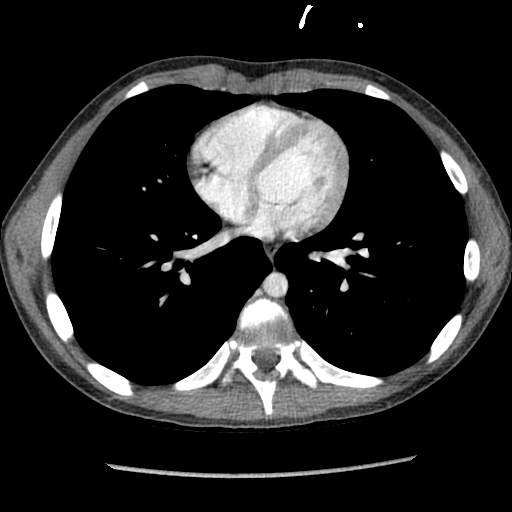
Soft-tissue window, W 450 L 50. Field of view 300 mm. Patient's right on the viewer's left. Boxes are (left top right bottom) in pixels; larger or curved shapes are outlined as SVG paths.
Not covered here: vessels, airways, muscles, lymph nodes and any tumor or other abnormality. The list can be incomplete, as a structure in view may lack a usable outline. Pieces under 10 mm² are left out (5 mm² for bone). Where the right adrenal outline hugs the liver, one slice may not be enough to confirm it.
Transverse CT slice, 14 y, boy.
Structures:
The spinal canal is at outline M263 348H270L274 350L279 356L278 363L268 371H264L258 368L252 360L254 352L256 350Z. Right lung at outline M175 85L236 96L246 94L252 101L212 119L199 128L187 144L185 170L189 183L200 200L217 215L220 225L204 241L192 247L173 249L170 258L163 261L159 269L168 272L176 262L192 264L245 236L260 242L271 270L241 306L231 334L200 367L170 383H138L90 356L76 338L74 326L54 283L52 252L66 185L95 131L114 109L127 100L157 88Z with a hole M150 259L158 261L149 268H138Z with a hole M182 266L192 278L189 286L177 278L175 271Z with a hole M166 291L170 295L158 308L157 299Z. Left lung: outline M315 90L353 92L384 100L403 111L435 149L463 206L467 240L461 264L463 293L457 308L416 361L386 375H369L339 367L325 359L298 332L286 303L290 283L275 262L277 252L285 244H297L324 230L335 218L348 189L350 154L339 131L307 109L276 100L281 94H305Z with a hole M357 231L366 234L362 242L350 239Z with a hole M346 245L356 249L366 247L370 251L367 259L351 256L347 261L355 270L377 275V280L355 272L347 274L326 260L312 262L306 255L310 249H333Z with a hole M343 277L348 280L350 288L342 293L339 284Z. The heart is at outline M252 103L273 104L313 115L330 126L345 145L348 175L341 203L323 228L303 239H264L234 227L200 197L190 182L189 152L193 142L221 117Z. Esophagus: (265 242 277 255). Bones at outline M58 196L60 197L61 203L59 217L53 239V245L50 252L44 256L41 250V234L43 223L52 202Z; outline M50 294L55 295L61 301L72 327L70 335L64 340L60 337L54 328L48 313L46 302Z; outline M91 364L100 365L123 377L127 381L131 393L129 395H122L100 383L88 369V367Z; (128 82 147 96); outline M232 340L239 346L245 348L254 347L251 350L250 358L256 366V369L252 372V375L262 382L267 381L275 383L271 401V413H266L259 392L242 370L234 365L240 356V351L237 347L229 349V355L223 367L212 381L189 390L179 389L177 387L176 384L179 381L205 366L226 342L229 343Z; outline M260 299H266L278 305L282 309L285 316L279 314L274 316L272 319H266L264 321H260L257 324L253 323L242 326L241 319L244 309Z; outline M297 341L300 343L303 341L320 358L332 366L354 374L375 378L379 382L369 387L358 388L322 381L316 377L315 386L313 387L298 378L290 368L282 375L276 369L281 359L280 351L283 346H289Z with a hole M297 346L300 347L302 359L311 367L314 372L313 374L303 369L294 359L291 353Z; (366 85 387 98); outline M455 316H459L461 318L460 326L455 337L438 357L430 361L429 359L432 353V344L443 328Z; outline M443 152L447 154L462 171L467 184V189L465 191L461 192L458 190L450 178L442 160Z; outline M470 241H473L477 245L479 250V269L477 275L472 279L468 278L464 273V255L466 246Z. The skin surface is at outline M194 55L252 62L322 58L374 68L427 99L473 149L510 217V288L472 348L433 384L395 407L362 417L261 430L187 427L125 415L99 404L64 379L38 351L1 280V219L62 131L100 92L144 64Z.